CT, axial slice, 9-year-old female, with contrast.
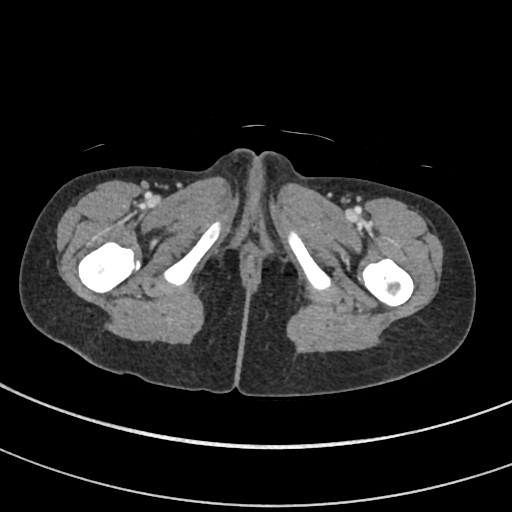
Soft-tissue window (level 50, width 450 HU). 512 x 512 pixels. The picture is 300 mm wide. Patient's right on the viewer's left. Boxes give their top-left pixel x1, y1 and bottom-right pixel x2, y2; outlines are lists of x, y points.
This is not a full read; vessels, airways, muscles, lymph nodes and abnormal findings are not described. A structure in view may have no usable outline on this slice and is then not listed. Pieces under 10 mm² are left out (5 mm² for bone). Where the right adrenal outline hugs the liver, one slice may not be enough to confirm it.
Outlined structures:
Upper right femur: x1=79 y1=242 x2=140 y2=292
Upper left femur: x1=361 y1=259 x2=413 y2=305
Remaining bones: outline [216, 222, 219, 226, 217, 237, 193, 267, 186, 280, 179, 285, 169, 282, 165, 278, 165, 272, 174, 264, 181, 260, 194, 247, 206, 231]; outline [292, 232, 296, 234, 300, 239, 316, 265, 329, 278, 329, 285, 326, 288, 318, 289, 314, 287, 308, 279, 290, 245, 289, 237]
Body surface (skin): outline [239, 149, 277, 153, 300, 172, 311, 176, 359, 178, 407, 190, 441, 207, 453, 220, 465, 242, 475, 280, 473, 318, 460, 345, 437, 365, 390, 383, 328, 395, 253, 397, 239, 393, 173, 389, 111, 373, 52, 341, 31, 323, 19, 294, 22, 256, 38, 216, 64, 184, 89, 172, 124, 166, 198, 170]